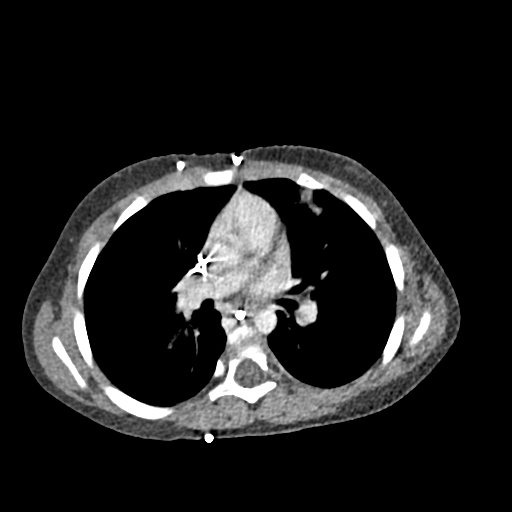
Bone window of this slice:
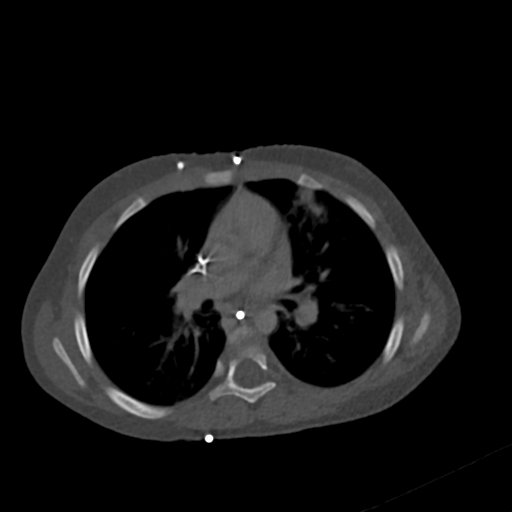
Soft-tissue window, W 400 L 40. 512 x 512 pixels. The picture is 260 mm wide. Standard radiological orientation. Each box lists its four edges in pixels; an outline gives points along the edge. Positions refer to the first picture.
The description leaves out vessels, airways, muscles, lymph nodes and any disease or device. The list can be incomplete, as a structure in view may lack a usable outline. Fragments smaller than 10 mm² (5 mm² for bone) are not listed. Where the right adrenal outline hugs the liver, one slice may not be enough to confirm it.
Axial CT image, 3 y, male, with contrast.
Structures:
[{"structure": "spinal canal", "location": ["outline (245, 358) (254, 360) (265, 373) (266, 378) (261, 384) (248, 388) (239, 385) (234, 379) (236, 367)"]},
{"structure": "right lung", "location": ["outline (227, 185) (233, 187) (230, 197) (213, 219) (195, 263) (173, 288) (175, 311) (184, 324) (190, 321) (193, 312) (204, 301) (213, 303) (225, 334) (223, 351) (211, 377) (194, 395) (167, 406) (140, 401) (116, 386) (99, 367) (92, 353) (84, 314) (84, 290) (90, 272) (114, 232) (155, 198) (170, 192)"]},
{"structure": "left lung", "location": ["outline (273, 178) (293, 182) (297, 186) (296, 203) (316, 217) (324, 212) (315, 200) (317, 190) (327, 192) (349, 207) (374, 234) (391, 273) (395, 310) (381, 352) (360, 375) (333, 387) (314, 385) (294, 376) (268, 343) (281, 317) (293, 320) (304, 330) (318, 319) (318, 301) (312, 295) (316, 286) (310, 283) (302, 288) (303, 277) (294, 271) (289, 224) (266, 198) (250, 188) (253, 182)"]},
{"structure": "heart", "location": ["outline (239, 187) (269, 204) (287, 238) (289, 282) (282, 293) (270, 299) (243, 299) (218, 293) (202, 278) (196, 266) (212, 224)"]},
{"structure": "esophagus", "location": ["outline (233, 299) (248, 302) (252, 306) (253, 318) (248, 324) (239, 324) (235, 318) (223, 313) (222, 304) (228, 300)"]},
{"structure": "bones", "location": ["outline (55, 337) (60, 341) (68, 357) (84, 381) (85, 384) (83, 386) (81, 386) (77, 382) (70, 369) (54, 350) (52, 341)", "outline (76, 313) (79, 313) (84, 321) (85, 331) (91, 353) (90, 365) (87, 363) (81, 354) (76, 341) (74, 333) (74, 318)", "outline (96, 244) (99, 245) (98, 252) (91, 266) (81, 291) (81, 294) (78, 296) (78, 274) (80, 267) (89, 251)", "outline (107, 387) (114, 388) (134, 400) (148, 406) (154, 408) (167, 409) (170, 410) (170, 412) (158, 418) (145, 418) (137, 416) (126, 411) (116, 404) (106, 393) (105, 389)", "outline (138, 197) (142, 197) (146, 201) (146, 203) (126, 218) (117, 227) (114, 228) (115, 224) (125, 209)", "left=204, top=170, right=232, bottom=184", "outline (250, 346) (258, 347) (260, 351) (265, 355) (267, 369) (262, 369) (250, 357) (243, 356) (235, 367) (233, 380) (243, 388) (253, 388) (268, 381) (274, 382) (275, 386) (253, 402) (249, 402) (233, 394) (220, 395) (212, 400) (210, 399) (210, 392) (226, 380) (230, 361) (238, 359) (241, 356) (240, 355) (242, 351)", "left=215, top=361, right=223, bottom=375", "left=229, top=325, right=251, bottom=344", "left=297, top=174, right=323, bottom=187", "left=344, top=196, right=375, bottom=227", "outline (400, 317) (403, 318) (403, 331) (399, 345) (391, 358) (384, 363) (384, 350) (386, 344) (394, 324)", "outline (391, 245) (398, 251) (399, 258) (402, 264) (403, 286) (401, 289) (399, 289) (396, 284) (386, 254) (386, 248)", "left=411, top=312, right=430, bottom=343"]},
{"structure": "skin surface", "location": ["outline (274, 145) (315, 147) (347, 156) (372, 172) (401, 204) (443, 268) (459, 308) (455, 338) (431, 372) (393, 404) (363, 417) (280, 434) (212, 440) (156, 440) (127, 435) (89, 419) (47, 392) (26, 361) (22, 341) (23, 313) (38, 274) (81, 200) (113, 173) (149, 158) (169, 154) (235, 152)"]}]